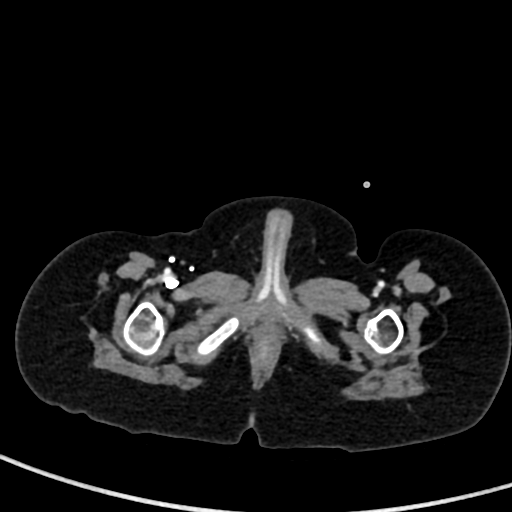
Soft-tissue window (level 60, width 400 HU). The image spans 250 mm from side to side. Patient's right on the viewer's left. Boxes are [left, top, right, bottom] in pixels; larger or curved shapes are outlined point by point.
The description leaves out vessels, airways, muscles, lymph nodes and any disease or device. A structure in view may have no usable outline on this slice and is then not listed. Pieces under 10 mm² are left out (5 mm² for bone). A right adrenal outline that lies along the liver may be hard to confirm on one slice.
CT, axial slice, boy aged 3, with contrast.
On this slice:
| Organ or tissue | Where |
|---|---|
| Right proximal femur | [123, 302, 164, 354] |
| Left proximal femur | [363, 308, 403, 354] |
| Other bones | outline 232,318 235,318 238,321 236,328 214,349 206,354 200,353 198,351 200,344; [307, 330, 317, 341] |
| Skin surface | outline 256,196 296,197 331,208 347,220 366,252 375,250 389,236 406,229 440,232 473,250 489,268 510,302 510,372 485,414 468,429 450,437 391,449 363,452 273,449 250,438 212,444 130,433 56,408 34,394 18,366 16,322 30,286 59,252 80,238 103,231 159,234 186,230 225,204 |